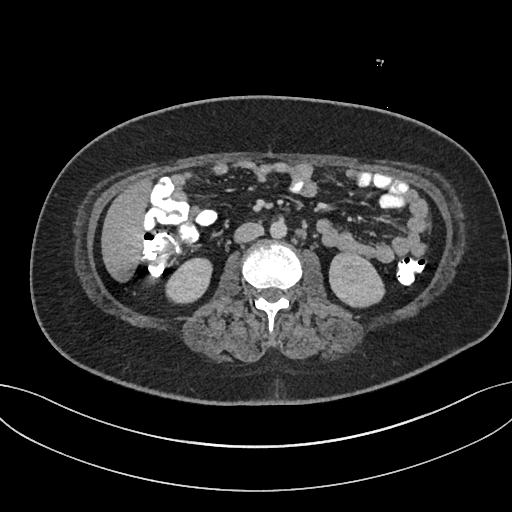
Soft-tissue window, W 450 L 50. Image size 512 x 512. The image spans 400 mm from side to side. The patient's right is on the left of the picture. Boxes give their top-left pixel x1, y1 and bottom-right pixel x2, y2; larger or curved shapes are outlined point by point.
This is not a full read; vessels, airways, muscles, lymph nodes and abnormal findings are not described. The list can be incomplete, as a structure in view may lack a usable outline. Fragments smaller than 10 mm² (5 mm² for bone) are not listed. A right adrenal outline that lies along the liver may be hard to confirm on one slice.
Axial CT, 15 y, boy, contrast given.
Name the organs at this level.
Spinal canal, liver, small intestine, large intestine, right kidney and left kidney.
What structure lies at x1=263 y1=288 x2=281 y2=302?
Spinal canal.
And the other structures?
Liver: outline [142, 179, 151, 182, 151, 189, 143, 213, 139, 256, 130, 278, 125, 283, 121, 283, 110, 274, 102, 257, 103, 223, 112, 202, 126, 188]
Small intestine: outline [185, 171, 192, 173, 192, 176, 182, 187, 187, 197, 188, 205, 213, 211, 217, 215, 211, 224, 205, 226, 192, 221, 198, 237, 190, 243, 182, 242, 174, 224, 160, 224, 155, 217, 153, 218, 155, 223, 153, 227, 149, 229, 144, 227, 145, 214, 152, 205, 150, 196, 158, 179, 162, 176, 171, 177]; outline [238, 161, 250, 161, 257, 165, 284, 162, 290, 166, 309, 163, 313, 166, 311, 180, 315, 183, 317, 190, 312, 196, 305, 196, 292, 192, 288, 188, 291, 184, 291, 176, 284, 171, 273, 171, 268, 173, 265, 176, 265, 181, 263, 182, 258, 179, 250, 168, 244, 166, 229, 166, 226, 172, 217, 175, 213, 171, 212, 165, 215, 163, 227, 164]; outline [347, 168, 399, 179, 426, 201, 431, 225, 427, 231, 419, 233, 420, 242, 426, 245, 421, 256, 407, 252, 400, 257, 395, 253, 391, 261, 385, 262, 377, 257, 368, 258, 353, 252, 340, 251, 336, 246, 326, 247, 322, 243, 323, 234, 317, 231, 317, 222, 324, 217, 329, 218, 336, 231, 348, 231, 357, 242, 369, 247, 375, 247, 375, 243, 380, 241, 391, 245, 395, 237, 407, 237, 410, 233, 406, 226, 413, 217, 409, 205, 381, 208, 378, 201, 387, 191, 373, 185, 361, 187, 346, 175]
Large intestine: x1=138 y1=228 x2=182 y2=276; x1=396 y1=255 x2=427 y2=285
Right kidney: x1=166 y1=258 x2=211 y2=304
Left kidney: x1=329 y1=253 x2=384 y2=307
Bones: x1=242 y1=244 x2=301 y2=288; outline [259, 298, 263, 298, 270, 303, 276, 302, 281, 298, 285, 298, 289, 303, 286, 307, 280, 308, 276, 312, 273, 318, 272, 329, 270, 329, 268, 326, 268, 315, 262, 309, 259, 309, 256, 306, 256, 301]
Skin surface: outline [228, 96, 293, 96, 370, 106, 422, 122, 464, 148, 487, 177, 510, 239, 510, 300, 491, 332, 469, 349, 398, 383, 353, 397, 308, 405, 218, 406, 177, 401, 113, 383, 66, 359, 42, 331, 30, 293, 34, 233, 56, 178, 84, 146, 123, 122, 178, 104]